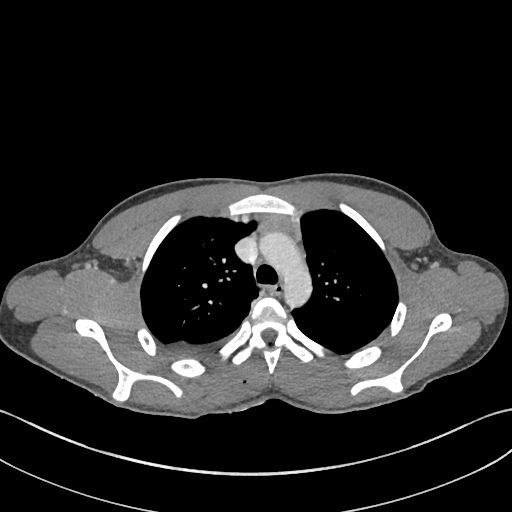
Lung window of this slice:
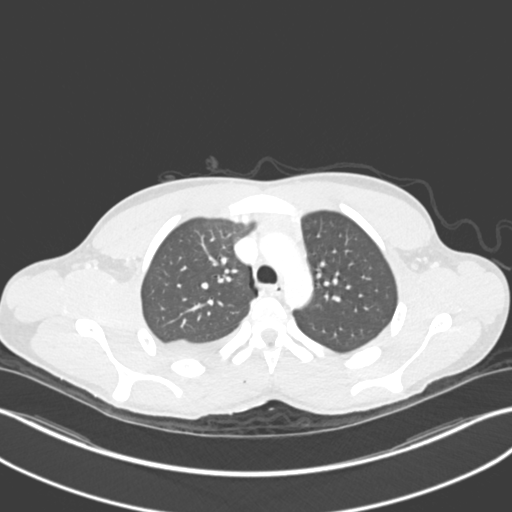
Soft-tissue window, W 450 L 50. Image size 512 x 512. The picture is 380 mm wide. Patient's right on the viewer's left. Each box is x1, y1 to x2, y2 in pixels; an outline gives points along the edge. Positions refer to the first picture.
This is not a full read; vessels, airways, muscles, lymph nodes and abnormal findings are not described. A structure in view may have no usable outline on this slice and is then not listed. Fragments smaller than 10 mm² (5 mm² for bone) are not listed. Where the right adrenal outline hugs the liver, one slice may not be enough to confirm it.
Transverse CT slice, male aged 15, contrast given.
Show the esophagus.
At x1=270 y1=282 x2=283 y2=296.
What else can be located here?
- Spinal canal: outline [265, 328, 273, 328, 276, 331, 276, 337, 273, 341, 266, 341, 263, 339, 261, 333, 262, 330]
- Right lung: outline [198, 217, 223, 218, 245, 225, 254, 223, 254, 227, 233, 244, 233, 251, 251, 267, 249, 280, 257, 295, 249, 303, 247, 314, 230, 333, 203, 343, 185, 339, 164, 342, 151, 331, 142, 313, 142, 281, 164, 239, 183, 222]; 61.1 cm²
- Left lung: outline [316, 210, 333, 210, 350, 218, 377, 245, 397, 287, 397, 304, 391, 320, 371, 340, 346, 353, 338, 353, 311, 339, 301, 331, 292, 314, 309, 301, 314, 289, 300, 220]; 57.4 cm²
- Thymus: outline [268, 214, 284, 215, 287, 216, 293, 222, 297, 223, 299, 225, 299, 237, 297, 238, 281, 230, 260, 230, 258, 226, 262, 218]; 3.5 cm²
- Bones: outline [79, 319, 93, 320, 101, 328, 111, 354, 119, 363, 128, 369, 143, 375, 159, 376, 170, 381, 181, 390, 180, 396, 178, 397, 169, 387, 161, 382, 152, 379, 137, 379, 131, 384, 129, 395, 126, 399, 117, 400, 114, 398, 112, 394, 118, 384, 118, 371, 98, 341, 92, 337, 83, 336, 77, 331, 75, 328, 75, 323]; outline [141, 329, 146, 330, 154, 342, 155, 353, 153, 355, 150, 355, 142, 347, 138, 339, 137, 335]; outline [174, 216, 179, 216, 179, 219, 158, 244, 147, 266, 145, 269, 143, 269, 142, 265, 144, 261, 144, 256, 151, 241, 160, 228]; outline [183, 359, 195, 360, 203, 367, 204, 370, 199, 375, 192, 377, 183, 376, 179, 374, 172, 368, 172, 365, 175, 362]; outline [265, 319, 272, 319, 286, 327, 287, 323, 292, 320, 302, 334, 321, 347, 323, 354, 318, 355, 287, 330, 285, 332, 291, 340, 309, 352, 312, 356, 308, 361, 302, 360, 284, 344, 280, 346, 275, 344, 278, 332, 272, 327, 266, 327, 260, 332, 260, 337, 265, 345, 263, 347, 254, 346, 249, 355, 238, 364, 234, 363, 233, 359, 249, 346, 249, 341, 252, 337, 251, 333, 242, 344, 227, 356, 224, 356, 220, 352, 240, 330, 244, 322, 248, 322, 251, 327]; outline [259, 194, 273, 196, 287, 202, 293, 207, 293, 213, 289, 214, 265, 211, 251, 211, 233, 215, 230, 213, 229, 207, 232, 204, 244, 198]; outline [268, 297, 276, 300, 283, 308, 286, 316, 284, 318, 279, 316, 272, 308, 269, 307, 265, 307, 258, 317, 252, 317, 253, 307, 261, 299]; outline [278, 348, 279, 355, 273, 371, 270, 372, 264, 352, 272, 352]; outline [341, 204, 348, 206, 356, 211, 374, 229, 383, 242, 383, 248, 364, 228, 341, 209]; outline [374, 346, 379, 349, 380, 354, 373, 362, 358, 368, 350, 368, 346, 365, 346, 362, 355, 354]; outline [441, 313, 446, 313, 449, 315, 451, 318, 451, 325, 444, 331, 439, 331, 432, 334, 425, 347, 404, 368, 400, 376, 400, 382, 402, 386, 400, 391, 393, 392, 384, 386, 373, 385, 365, 387, 357, 393, 352, 394, 351, 390, 357, 383, 366, 380, 377, 379, 393, 373, 409, 360, 423, 343, 433, 319]; outline [400, 303, 402, 303, 405, 306, 406, 313, 402, 326, 396, 334, 392, 335, 391, 323, 396, 309]
- Skin surface: outline [328, 173, 366, 176, 404, 191, 423, 208, 443, 244, 456, 252, 482, 258, 500, 272, 509, 289, 509, 310, 494, 343, 475, 363, 432, 381, 409, 397, 369, 409, 320, 413, 270, 399, 239, 411, 177, 417, 142, 413, 113, 405, 33, 363, 1, 342, 0, 300, 9, 282, 34, 264, 59, 258, 74, 250, 110, 210, 130, 196, 161, 184, 195, 178, 272, 182]